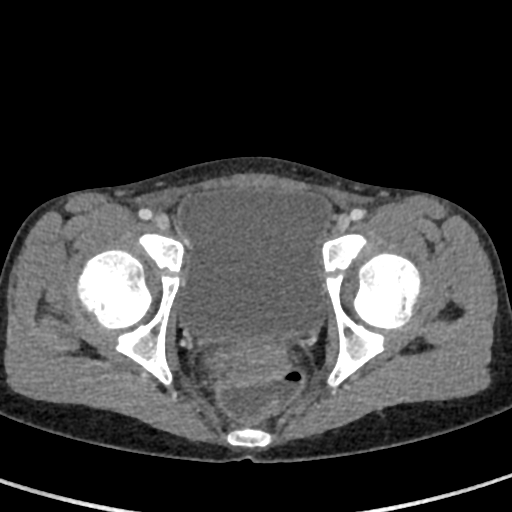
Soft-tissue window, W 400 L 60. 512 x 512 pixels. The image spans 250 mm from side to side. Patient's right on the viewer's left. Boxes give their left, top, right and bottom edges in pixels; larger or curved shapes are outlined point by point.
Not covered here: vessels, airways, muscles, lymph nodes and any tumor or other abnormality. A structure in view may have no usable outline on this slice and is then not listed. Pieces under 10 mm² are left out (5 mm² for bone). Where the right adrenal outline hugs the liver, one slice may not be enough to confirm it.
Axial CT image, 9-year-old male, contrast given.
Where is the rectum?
Outline (286, 367) (297, 367) (303, 371) (304, 387) (294, 400) (268, 419) (257, 423) (241, 423) (217, 408) (215, 390) (220, 383).
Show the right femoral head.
Outline (106, 250) (122, 250) (142, 264) (151, 296) (149, 307) (142, 318) (118, 329) (105, 327) (96, 321) (83, 306) (77, 289) (84, 265) (95, 255).
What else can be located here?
Urinary bladder: outline (244, 188) (313, 192) (323, 197) (331, 207) (331, 224) (321, 243) (325, 315) (319, 327) (298, 343) (198, 338) (180, 323) (178, 303) (191, 246) (178, 225) (180, 208) (193, 194)
Large intestine: outline (246, 341) (267, 341) (282, 345) (289, 357) (289, 363) (213, 381) (204, 369) (203, 362) (206, 351) (215, 345)
Left femoral head: outline (381, 253) (407, 258) (416, 266) (420, 275) (419, 298) (411, 319) (406, 324) (391, 330) (364, 322) (354, 307) (354, 299) (359, 287) (358, 270) (367, 260)
Other bones: outline (162, 276) (177, 277) (179, 279) (177, 290) (169, 309) (165, 330) (164, 353) (167, 367) (171, 374) (171, 380) (167, 384) (141, 364) (116, 349) (119, 343) (118, 338) (121, 335) (132, 332) (141, 325) (148, 324) (155, 317) (163, 296); outline (146, 234) (156, 234) (167, 238) (171, 238) (182, 245) (183, 253) (181, 258) (181, 264) (178, 271) (171, 271) (166, 266) (161, 268) (156, 263) (155, 260) (150, 256) (139, 241) (140, 238); outline (246, 429) (258, 430) (267, 434) (269, 436) (269, 441) (262, 446) (244, 444) (234, 445) (228, 440) (229, 435) (233, 435) (235, 432); outline (350, 234) (360, 235) (365, 240) (365, 243) (361, 247) (356, 256) (344, 269) (340, 269) (337, 267) (332, 271) (327, 271) (324, 265) (322, 251) (324, 244) (330, 240); outline (340, 274) (342, 276) (339, 288) (339, 304) (341, 309) (355, 324) (381, 335) (383, 337) (383, 349) (338, 384) (331, 385) (328, 381) (338, 360) (339, 332) (326, 280) (329, 277) (335, 278)
Skin surface: outline (245, 156) (290, 160) (360, 182) (434, 194) (470, 213) (490, 237) (510, 286) (510, 411) (414, 443) (300, 464) (206, 464) (152, 457) (83, 443) (1, 417) (1, 259) (26, 218) (40, 205) (69, 192) (134, 182) (193, 164)